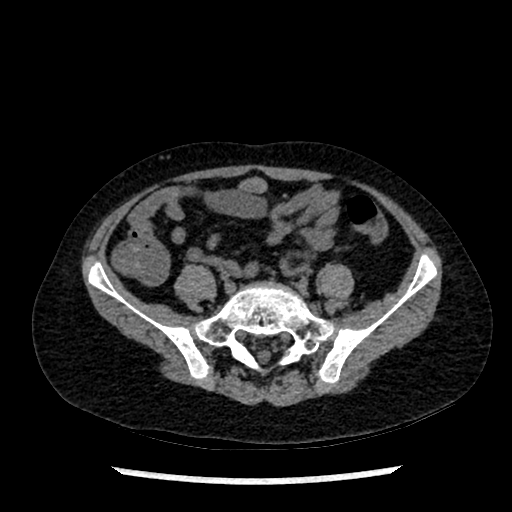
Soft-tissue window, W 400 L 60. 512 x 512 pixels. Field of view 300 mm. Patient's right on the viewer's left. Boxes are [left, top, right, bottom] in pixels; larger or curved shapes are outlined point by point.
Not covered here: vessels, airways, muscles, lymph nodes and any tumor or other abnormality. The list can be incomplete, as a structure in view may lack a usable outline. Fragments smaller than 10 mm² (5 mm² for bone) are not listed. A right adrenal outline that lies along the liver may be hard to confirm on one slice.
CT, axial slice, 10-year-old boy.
Anatomy:
Small intestine at outline 314,183 340,191 339,212 332,227 334,243 320,251 317,260 295,276 283,274 280,260 288,250 302,247 295,241 298,235 292,231 279,243 269,245 266,242 271,230 268,215 250,218 220,213 210,209 201,197 188,195 176,199 185,215 183,218 168,217 164,204 147,218 155,225 154,233 130,225 127,219 144,198 165,187 193,186 203,191 234,189 265,198 268,212 275,204 286,201; [170, 226, 186, 244]; outline 192,247 197,247 201,249 207,255 216,255 223,259 234,259 240,267 244,266 249,261 254,260 258,264 258,271 253,277 233,277 224,268 217,265 200,261 188,260 186,254 187,251; [206, 232, 219, 249]; 30.6 cm². Large intestine: [110, 228, 170, 286]; [345, 193, 389, 245]; 13.8 cm². Urinary bladder: [237, 177, 267, 193]; 1.4 cm². Bones at outline 97,262 101,265 103,275 117,295 128,304 140,313 163,326 183,327 189,332 195,347 208,366 207,373 204,377 197,378 190,373 188,364 183,354 164,332 125,303 95,286 88,280 90,269; outline 252,288 281,290 297,297 313,316 331,326 332,332 314,351 303,353 298,359 282,364 280,362 290,353 295,343 291,333 279,331 257,334 238,329 234,332 234,338 253,358 256,368 237,359 228,345 216,345 198,336 195,329 198,324 217,315 235,295; outline 423,255 426,255 433,263 436,274 408,297 351,350 344,360 339,376 335,381 324,381 319,371 327,355 334,346 334,340 338,332 341,329 365,329 383,317 407,292 413,281 420,258. Skin surface: outline 294,140 340,146 376,161 416,189 450,225 483,283 491,308 491,344 485,364 473,385 448,407 418,421 356,437 291,445 259,445 132,431 106,423 62,398 38,362 32,338 32,311 40,285 66,230 89,199 131,165 168,148 204,141 264,144.